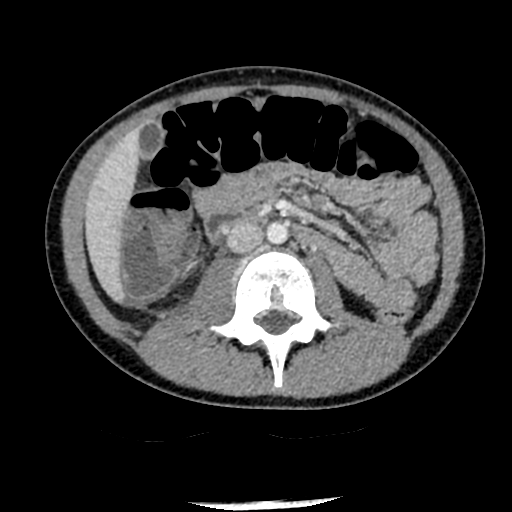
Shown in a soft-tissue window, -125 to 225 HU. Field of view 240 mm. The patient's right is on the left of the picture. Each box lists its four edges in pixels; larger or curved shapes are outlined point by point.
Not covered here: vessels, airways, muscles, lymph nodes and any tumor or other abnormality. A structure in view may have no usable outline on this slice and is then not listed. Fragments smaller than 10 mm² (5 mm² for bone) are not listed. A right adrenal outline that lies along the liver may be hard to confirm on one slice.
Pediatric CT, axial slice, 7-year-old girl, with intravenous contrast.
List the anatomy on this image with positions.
- Liver: outline (135, 128) (137, 164) (125, 204) (117, 250) (117, 272) (123, 300) (116, 303) (101, 286) (90, 263) (84, 229) (85, 204) (96, 172) (114, 148); 11.5 cm²
- Large intestine: outline (273, 93) (338, 103) (347, 107) (357, 120) (381, 120) (412, 143) (420, 155) (418, 167) (411, 173) (385, 173) (368, 180) (346, 178) (289, 161) (262, 159) (246, 172) (223, 173) (213, 186) (195, 187) (190, 191) (193, 218) (202, 242) (195, 260) (177, 286) (167, 296) (152, 303) (139, 304) (127, 299) (120, 279) (122, 231) (140, 164) (152, 160) (163, 142) (163, 129) (158, 121) (160, 114) (183, 103); left=374, top=307, right=414, bottom=325; 58.6 cm²
- Gallbladder: left=136, top=120, right=161, bottom=160; 1.7 cm²
- Small intestine: outline (265, 160) (291, 163) (349, 180) (372, 181) (385, 175) (418, 174) (430, 185) (429, 208) (439, 221) (439, 264) (432, 280) (419, 292) (413, 307) (375, 306) (338, 281) (318, 246) (297, 243) (290, 226) (292, 221) (329, 236) (364, 257) (372, 266) (378, 265) (365, 240) (370, 225) (350, 207) (335, 201) (301, 175) (288, 177) (271, 191) (237, 209) (210, 209) (199, 216) (192, 190) (210, 189) (222, 175) (247, 173); 33.4 cm²
- Duodenum: outline (257, 199) (264, 200) (264, 205) (254, 217) (235, 223) (223, 225) (220, 229) (220, 239) (216, 243) (214, 243) (208, 237) (204, 227) (204, 218) (209, 211) (236, 211); 2.4 cm²
- Bones: outline (269, 252) (287, 254) (301, 264) (314, 291) (315, 309) (329, 324) (324, 330) (316, 328) (307, 342) (290, 342) (283, 361) (281, 385) (278, 387) (274, 384) (269, 350) (261, 339) (244, 344) (235, 336) (229, 337) (212, 329) (232, 319) (236, 290) (243, 271) (252, 260) with a hole (273, 290) (282, 296) (287, 309) (302, 317) (286, 332) (275, 336) (252, 320) (259, 311) (270, 306) (269, 295)
- Skin surface: outline (249, 65) (319, 72) (382, 96) (421, 123) (452, 153) (475, 192) (485, 242) (483, 274) (475, 301) (457, 333) (433, 361) (408, 380) (376, 397) (342, 407) (307, 410) (244, 409) (183, 399) (139, 381) (104, 357) (74, 324) (55, 291) (46, 258) (46, 213) (58, 174) (77, 146) (113, 114) (162, 86) (202, 72)